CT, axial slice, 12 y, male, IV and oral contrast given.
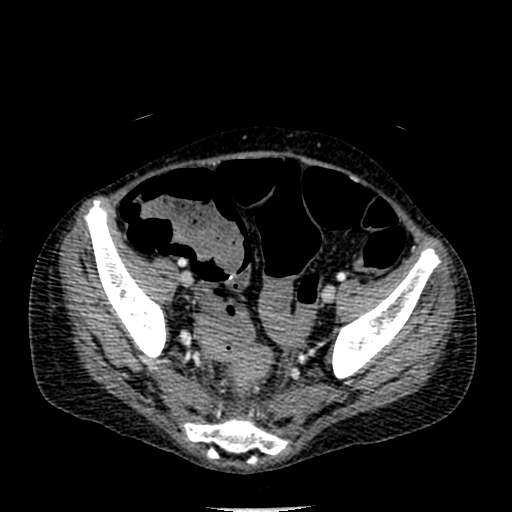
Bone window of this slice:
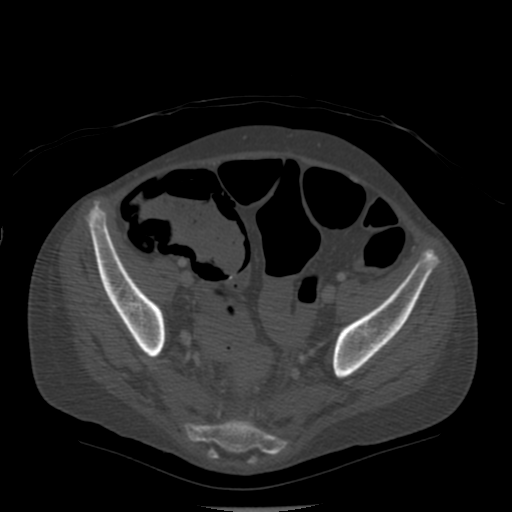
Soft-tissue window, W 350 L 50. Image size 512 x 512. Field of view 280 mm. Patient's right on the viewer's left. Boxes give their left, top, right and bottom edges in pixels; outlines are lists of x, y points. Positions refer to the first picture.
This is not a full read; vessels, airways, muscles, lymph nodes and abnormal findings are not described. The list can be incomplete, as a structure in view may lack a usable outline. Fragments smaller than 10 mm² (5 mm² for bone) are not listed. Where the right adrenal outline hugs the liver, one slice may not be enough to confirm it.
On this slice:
Large bowel at outline (262, 157) (302, 160) (346, 174) (389, 202) (405, 227) (407, 238) (394, 264) (384, 272) (374, 274) (368, 272) (360, 260) (364, 238) (359, 232) (342, 236) (328, 234) (326, 245) (314, 262) (320, 275) (320, 289) (312, 331) (305, 340) (286, 350) (280, 349) (266, 335) (274, 354) (271, 365) (258, 384) (241, 389) (233, 382) (228, 370) (208, 357) (196, 341) (193, 323) (197, 303) (191, 272) (176, 258) (136, 248) (127, 236) (127, 223) (120, 217) (119, 205) (130, 188) (160, 172); area 108.8 cm². Bone at outline (95, 202) (105, 213) (107, 229) (126, 271) (137, 286) (159, 307) (163, 315) (165, 340) (160, 352) (154, 357) (147, 355) (136, 343) (108, 299) (100, 280) (86, 220); outline (234, 420) (248, 422) (259, 430) (282, 440) (285, 442) (284, 447) (274, 454) (267, 453) (259, 447) (252, 447) (245, 451) (229, 451) (208, 438) (204, 441) (194, 441) (188, 436) (186, 430) (187, 424) (218, 426); outline (427, 249) (434, 252) (438, 263) (429, 274) (404, 324) (368, 361) (351, 374) (338, 377) (333, 369) (332, 358) (340, 331) (377, 307) (405, 279). Body surface (skin) at outline (246, 126) (320, 132) (355, 146) (396, 181) (454, 248) (465, 267) (473, 293) (477, 349) (469, 387) (447, 416) (428, 427) (381, 443) (341, 449) (265, 473) (236, 475) (200, 467) (75, 417) (43, 396) (32, 369) (28, 301) (36, 260) (57, 222) (86, 195) (173, 150) (211, 134).